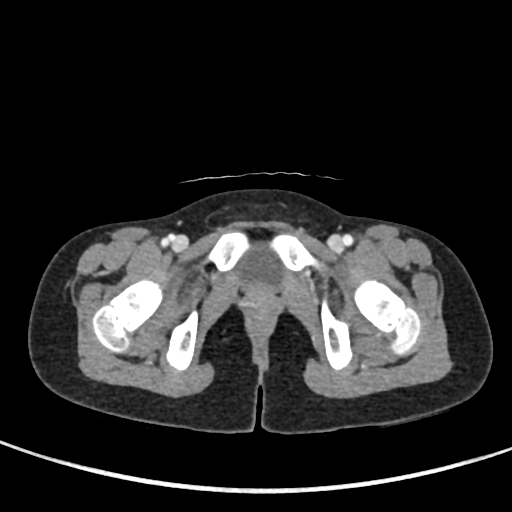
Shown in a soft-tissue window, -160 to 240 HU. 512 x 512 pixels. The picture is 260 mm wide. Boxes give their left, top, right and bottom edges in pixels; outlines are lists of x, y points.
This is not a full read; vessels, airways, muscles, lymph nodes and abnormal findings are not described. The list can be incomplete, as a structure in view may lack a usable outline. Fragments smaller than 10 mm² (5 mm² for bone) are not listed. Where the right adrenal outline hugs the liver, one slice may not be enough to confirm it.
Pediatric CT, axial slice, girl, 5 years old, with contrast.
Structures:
| Label | Position |
|---|---|
| Urinary bladder | outline (254, 243) (268, 244) (283, 263) (285, 269) (284, 279) (279, 286) (243, 286) (239, 283) (236, 276) (238, 259) |
| Rectum | outline (258, 313) (266, 314) (271, 321) (269, 330) (265, 338) (261, 341) (258, 341) (255, 338) (250, 327) (250, 317) (253, 314) |
| Right proximal femur | outline (139, 281) (149, 281) (159, 287) (159, 302) (156, 308) (135, 328) (123, 330) (128, 340) (128, 345) (121, 351) (114, 351) (99, 340) (94, 329) (94, 316) (100, 308) (108, 306) (114, 298) |
| Left proximal femur | outline (367, 281) (383, 284) (401, 300) (405, 308) (411, 308) (417, 315) (419, 323) (417, 336) (410, 347) (402, 353) (397, 353) (392, 349) (392, 344) (397, 336) (396, 332) (393, 329) (384, 331) (377, 327) (356, 304) (356, 290) (362, 283) |
| Other bones | outline (193, 312) (197, 314) (197, 327) (193, 354) (187, 367) (179, 370) (170, 364) (166, 355) (169, 349) (172, 332) (176, 327) (181, 325); outline (235, 232) (242, 234) (245, 237) (247, 247) (232, 267) (222, 271) (217, 267) (215, 262) (210, 259) (209, 256) (219, 239) (224, 234); outline (281, 235) (289, 235) (296, 238) (313, 258) (313, 260) (299, 270) (292, 270) (287, 267) (278, 252) (272, 245) (274, 240); outline (324, 303) (332, 316) (336, 320) (343, 322) (347, 326) (348, 330) (351, 357) (347, 364) (339, 369) (334, 368) (330, 364) (326, 355) (321, 319) (322, 305) |
| Skin surface | outline (239, 188) (278, 188) (299, 192) (347, 214) (417, 228) (444, 243) (469, 274) (491, 333) (491, 364) (476, 393) (454, 409) (407, 423) (293, 437) (261, 429) (212, 436) (139, 423) (82, 407) (50, 390) (32, 365) (28, 325) (38, 284) (56, 252) (71, 238) (90, 228) (160, 216) (204, 196) |